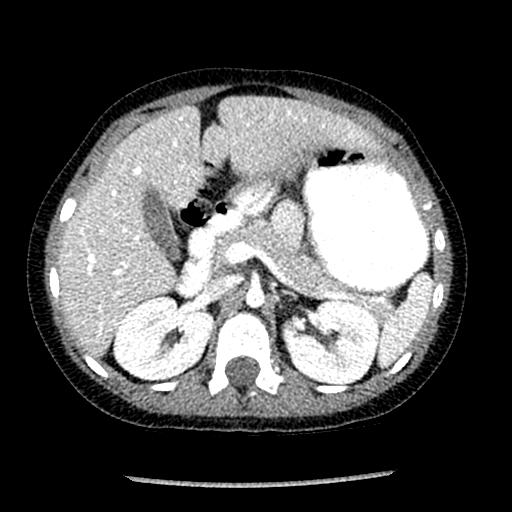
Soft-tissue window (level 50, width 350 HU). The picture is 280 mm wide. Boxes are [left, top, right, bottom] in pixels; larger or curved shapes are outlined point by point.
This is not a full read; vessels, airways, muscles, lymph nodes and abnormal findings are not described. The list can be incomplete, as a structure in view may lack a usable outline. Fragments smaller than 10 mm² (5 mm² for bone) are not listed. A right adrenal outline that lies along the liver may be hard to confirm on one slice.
Axial CT, 5 y, boy, with intravenous and oral contrast.
Anatomy:
[{"structure": "vertebral canal", "location": ["[226, 357, 258, 385]"]},
{"structure": "liver", "location": ["outline 235,96 278,96 313,104 353,123 387,152 346,144 331,145 269,171 248,176 234,173 230,159 225,157 203,166 199,188 176,210 167,204 154,185 142,186 137,194 141,226 156,251 173,268 175,283 171,290 131,305 120,318 106,351 100,356 88,353 68,329 60,285 62,242 82,197 114,148 142,125 172,110 192,106 200,114 201,138 209,126 220,123 219,103"]},
{"structure": "gallbladder", "location": ["[139, 187, 177, 256]"]},
{"structure": "spleen", "location": ["outline 422,273 430,276 432,291 421,326 407,348 390,364 381,367 378,364 378,347 382,331 392,314 406,299 414,279"]},
{"structure": "stomach", "location": ["outline 288,165 294,166 290,179 278,190 269,206 260,214 253,216 243,213 231,202 229,191 236,183 246,178 269,176", "outline 332,148 364,150 381,156 397,169 411,191 427,229 430,252 419,270 397,287 386,291 353,288 331,275 316,255 308,234 301,181 314,156"]},
{"structure": "pancreas", "location": ["outline 252,219 266,221 286,242 309,258 347,291 329,295 306,291 281,274 257,247 243,241 232,244 224,254 229,272 224,275 215,275 214,252 217,243", "outline 360,298 368,298 391,303 394,307 384,322 381,324 376,315 370,309 356,301"]},
{"structure": "duodenum", "location": ["outline 221,199 227,201 243,217 243,221 236,229 213,244 213,270 205,287 192,297 183,297 177,292 175,286 183,264 189,257 188,238 190,232 211,217 216,204"]},
{"structure": "small bowel", "location": ["[270, 198, 307, 250]"]},
{"structure": "large bowel", "location": ["[177, 196, 213, 227]"]},
{"structure": "right kidney", "location": ["outline 158,297 172,298 181,314 192,311 209,314 213,318 213,325 204,350 193,365 171,377 143,379 128,372 117,362 113,352 114,339 121,321 130,310"]},
{"structure": "left kidney", "location": ["outline 329,301 345,301 361,306 373,315 378,325 374,357 364,375 353,382 327,383 308,377 294,365 288,352 285,327 292,321 298,322 319,342 327,345 334,342 336,332 324,327 316,318 318,305"]},
{"structure": "bone", "location": ["[49, 268, 59, 296]", "[60, 198, 76, 220]", "[86, 356, 107, 376]", "[152, 382, 175, 390]", "outline 238,314 256,318 267,333 269,358 272,360 270,362 271,368 283,378 277,385 275,393 262,389 256,384 260,365 255,358 243,354 231,358 226,363 224,368 228,382 226,386 214,393 210,391 209,383 213,378 215,369 220,330 227,320", "[318, 385, 345, 393]", "[391, 353, 410, 373]", "[433, 284, 443, 307]", "[434, 230, 444, 250]"]},
{"structure": "body surface (skin)", "location": ["outline 214,67 302,70 360,88 403,119 447,190 461,223 467,255 467,282 461,318 454,339 436,370 410,398 389,413 315,433 143,429 106,415 90,404 67,380 46,348 32,315 26,279 30,233 46,192 96,120 114,102 154,80 188,70"]}]